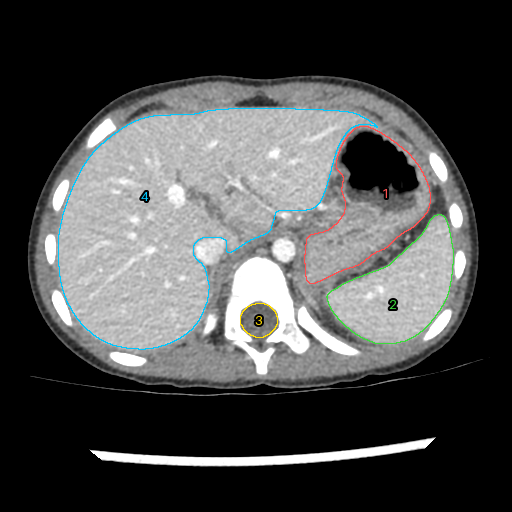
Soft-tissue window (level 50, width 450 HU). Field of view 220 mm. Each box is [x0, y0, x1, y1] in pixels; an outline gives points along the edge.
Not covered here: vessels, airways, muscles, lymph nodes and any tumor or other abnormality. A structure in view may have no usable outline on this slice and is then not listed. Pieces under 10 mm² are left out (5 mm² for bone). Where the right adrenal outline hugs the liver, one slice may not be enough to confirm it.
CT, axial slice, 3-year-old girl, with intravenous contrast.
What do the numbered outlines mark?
1: stomach
2: spleen
3: spinal canal
4: liver
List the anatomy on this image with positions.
Spinal canal at [240, 303, 277, 337]. Liver: outline 228,108 348,111 359,114 377,127 359,124 345,134 337,148 323,196 315,207 277,211 267,233 231,252 226,251 226,241 220,237 203,237 194,244 193,254 205,268 209,289 199,320 186,334 165,345 145,349 116,346 99,339 80,323 68,305 58,266 62,214 82,166 107,138 140,118; 82.5 cm². Spleen: outline 437,214 445,217 449,227 453,264 447,297 435,317 418,334 396,343 374,343 352,332 331,310 327,294 349,280 388,265; 17.0 cm². Stomach at outline 359,126 381,132 411,155 429,186 429,207 413,227 384,249 358,265 309,283 304,263 306,238 330,228 344,212 343,177 336,168 336,159 347,135; 20.3 cm². Right adrenal gland at [209, 269, 215, 298]. Left adrenal gland at outline 299,274 303,279 304,286 317,302 320,309 320,314 311,305 301,291 298,284. Bones: [45, 234, 56, 263]; [51, 290, 72, 325]; [52, 180, 69, 210]; [87, 118, 115, 147]; [110, 351, 145, 366]; [204, 314, 215, 333]; outline 254,257 266,258 281,270 293,303 295,323 309,343 305,351 297,353 283,341 266,341 279,325 277,312 260,300 244,307 240,312 240,327 251,338 246,343 261,353 273,348 264,374 259,374 254,360 248,353 225,335 226,310 232,295 234,274 244,262; outline 302,306 309,318 316,326 336,339 357,350 358,353 353,355 341,354 335,352 324,345 298,323 297,311; [423, 309, 451, 340]; [429, 152, 447, 181]; [449, 203, 462, 228]; [454, 251, 466, 278]. Skin surface at outline 210,75 246,78 323,75 358,80 393,94 424,119 462,176 477,229 477,271 473,292 459,326 439,349 403,371 317,390 291,391 268,387 200,389 145,385 116,377 83,360 56,336 38,308 28,271 32,219 53,167 80,130 113,100 152,84.